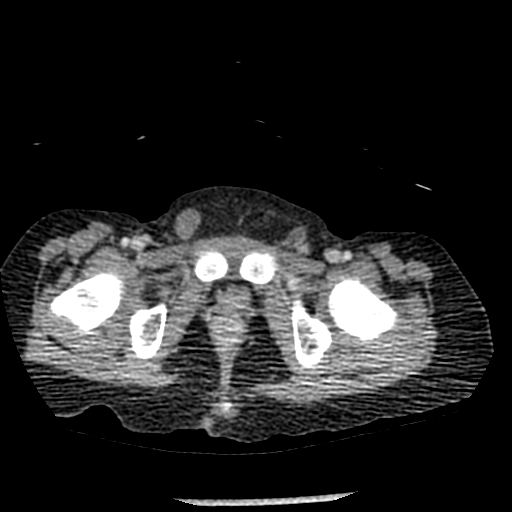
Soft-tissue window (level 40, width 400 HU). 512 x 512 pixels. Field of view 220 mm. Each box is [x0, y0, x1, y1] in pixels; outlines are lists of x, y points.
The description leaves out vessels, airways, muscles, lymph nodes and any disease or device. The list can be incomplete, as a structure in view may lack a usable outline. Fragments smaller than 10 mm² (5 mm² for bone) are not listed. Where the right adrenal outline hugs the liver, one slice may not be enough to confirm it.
Axial CT, 2 y, male, IV and oral contrast given.
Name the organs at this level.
Right proximal femur, rectum, prostate and left proximal femur.
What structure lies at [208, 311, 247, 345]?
Rectum.
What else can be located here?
Right proximal femur: outline 103,273 116,273 123,282 119,304 114,313 105,321 91,329 81,330 67,318 50,309 50,302 56,296 88,278
Prostate: [215, 285, 250, 311]
Left proximal femur: outline 351,276 363,283 397,313 393,325 385,333 370,341 360,339 342,330 332,321 328,313 327,296 330,290 339,281
Other bones: [130, 304, 166, 358]; [195, 252, 227, 281]; [240, 252, 275, 283]; [291, 301, 331, 367]
Outer skin contour: outline 216,186 245,187 274,194 309,210 340,234 406,231 424,235 438,243 475,291 489,323 489,356 472,389 454,403 423,413 342,431 277,437 252,443 196,431 139,433 102,409 72,415 56,411 32,379 1,303 1,260 34,223 48,214 66,209 95,209 149,218 185,194